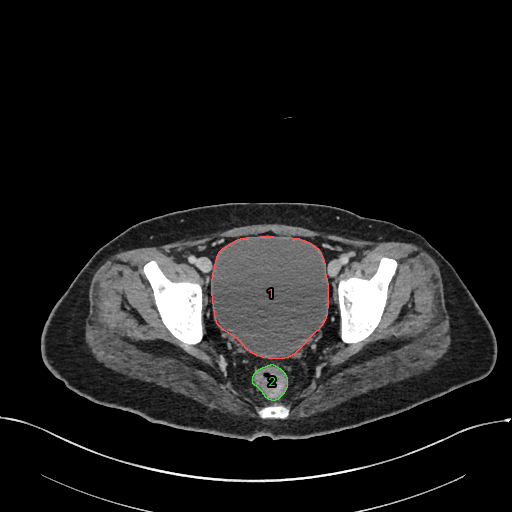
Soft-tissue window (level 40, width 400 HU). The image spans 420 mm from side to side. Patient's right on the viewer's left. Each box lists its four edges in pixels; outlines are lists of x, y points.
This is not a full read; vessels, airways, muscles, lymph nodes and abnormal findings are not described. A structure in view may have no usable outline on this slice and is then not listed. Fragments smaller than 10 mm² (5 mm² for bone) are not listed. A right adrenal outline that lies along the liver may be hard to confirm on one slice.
Axial CT image, boy, 15 years old, with contrast.
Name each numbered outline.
1: bladder
2: rectum
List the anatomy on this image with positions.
The bladder is at outline (260, 236) (291, 237) (309, 242) (319, 249) (325, 263) (328, 283) (326, 318) (294, 354) (284, 358) (262, 357) (250, 352) (223, 330) (214, 316) (211, 279) (218, 252) (237, 239). The rectum is at left=252, top=364, right=287, bottom=400. Bone: outline (152, 261) (156, 263) (161, 272) (171, 282) (188, 282) (198, 285) (201, 289) (201, 338) (196, 343) (183, 342) (164, 324) (156, 305) (152, 286) (144, 272) (145, 265); left=261, top=407, right=287, bottom=417; outline (383, 258) (394, 260) (396, 265) (387, 287) (387, 296) (381, 317) (371, 333) (365, 338) (357, 342) (344, 341) (342, 338) (338, 287) (342, 281) (351, 278) (371, 279). Body surface (skin): outline (233, 202) (320, 204) (388, 222) (418, 234) (451, 265) (487, 319) (497, 346) (491, 370) (476, 381) (400, 413) (306, 439) (236, 439) (155, 423) (135, 413) (87, 399) (50, 371) (40, 348) (46, 321) (78, 273) (105, 244) (132, 226) (157, 216).